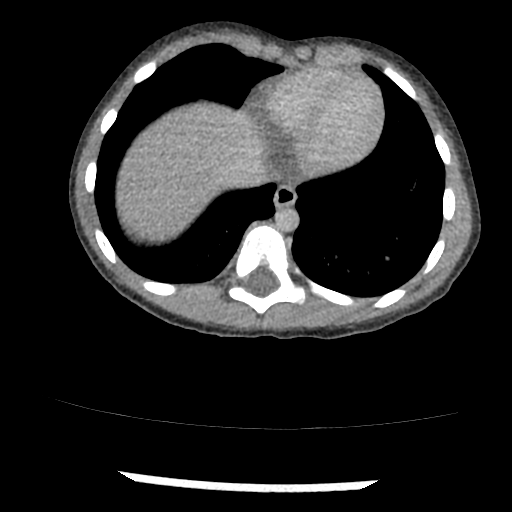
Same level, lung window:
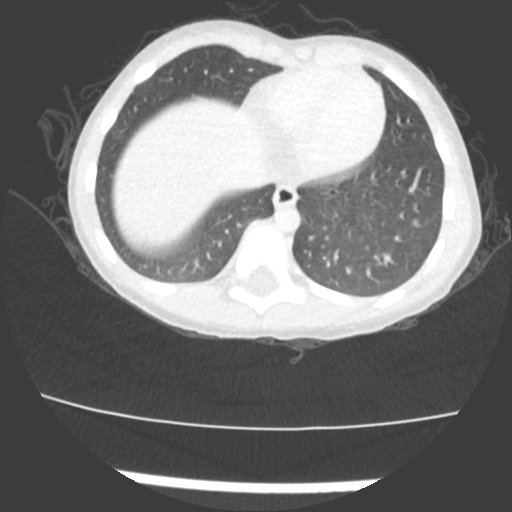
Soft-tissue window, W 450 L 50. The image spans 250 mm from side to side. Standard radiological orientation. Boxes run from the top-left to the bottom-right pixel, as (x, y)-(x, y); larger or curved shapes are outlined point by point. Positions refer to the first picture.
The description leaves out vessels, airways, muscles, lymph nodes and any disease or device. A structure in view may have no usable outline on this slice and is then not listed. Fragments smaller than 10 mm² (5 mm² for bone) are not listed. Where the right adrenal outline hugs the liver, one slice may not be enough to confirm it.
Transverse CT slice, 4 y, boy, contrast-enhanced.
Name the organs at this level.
Right lung, liver, heart, vertebral canal, left lung and esophagus.
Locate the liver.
Outline (198, 102) (209, 102) (234, 111) (244, 109) (259, 140) (269, 178) (258, 185) (223, 189) (169, 239) (137, 239) (125, 230) (117, 202) (120, 171) (128, 151) (135, 139) (154, 123) (175, 110); area 33.2 cm².
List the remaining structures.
- Right lung: outline (207, 44) (230, 46) (249, 59) (247, 94) (238, 106) (206, 97) (183, 101) (163, 110) (141, 127) (125, 148) (115, 170) (113, 212) (125, 240) (133, 248) (149, 253) (168, 248) (181, 240) (215, 201) (228, 194) (248, 192) (249, 222) (229, 260) (210, 279) (159, 281) (125, 263) (104, 232) (94, 196) (98, 157) (106, 133) (134, 87) (179, 54); area 34.6 cm²
- Heart: outline (312, 66) (347, 67) (369, 77) (381, 95) (382, 123) (371, 150) (355, 163) (316, 177) (297, 179) (277, 167) (248, 117) (247, 101) (256, 85) (264, 80); area 28.6 cm²
- Vertebral canal: (249, 267)-(277, 297)
- Left lung: (262, 62)-(281, 77); outline (367, 66) (386, 76) (419, 107) (443, 163) (444, 175) (441, 226) (421, 266) (406, 281) (389, 291) (360, 296) (331, 289) (311, 279) (296, 262) (292, 243) (300, 225) (300, 214) (296, 208) (298, 187) (357, 166) (374, 151) (380, 140) (386, 118) (384, 97) (380, 85) (365, 71); area 48.8 cm²
- Esophagus: (274, 184)-(295, 208)
- Bone: (85, 162)-(95, 191); (95, 230)-(115, 262); (100, 109)-(116, 133); (134, 62)-(155, 82); (143, 282)-(174, 296); outline (259, 226) (269, 226) (282, 237) (286, 252) (287, 274) (293, 285) (296, 288) (303, 289) (304, 292) (301, 303) (297, 301) (276, 302) (263, 312) (258, 312) (249, 304) (234, 299) (229, 294) (232, 288) (237, 287) (263, 298) (274, 292) (281, 284) (265, 259) (261, 259) (244, 276) (239, 276) (236, 271) (238, 257) (246, 236); outline (311, 282) (347, 296) (352, 302) (347, 305) (334, 303) (314, 292) (312, 290) (312, 286) (310, 283); (375, 289)-(404, 307); outline (386, 68) (390, 68) (406, 80) (412, 87) (415, 93) (415, 97) (412, 97) (401, 88) (385, 72); (424, 240)-(444, 272); (435, 134)-(450, 164); (443, 188)-(455, 219)
- Body surface (skin): outline (205, 22) (240, 23) (291, 39) (338, 36) (364, 40) (394, 52) (426, 78) (447, 108) (463, 143) (480, 219) (473, 253) (442, 296) (416, 313) (379, 329) (354, 335) (335, 338) (229, 337) (168, 323) (127, 299) (104, 278) (80, 241) (70, 207) (70, 173) (78, 143) (100, 101) (140, 53) (171, 32)